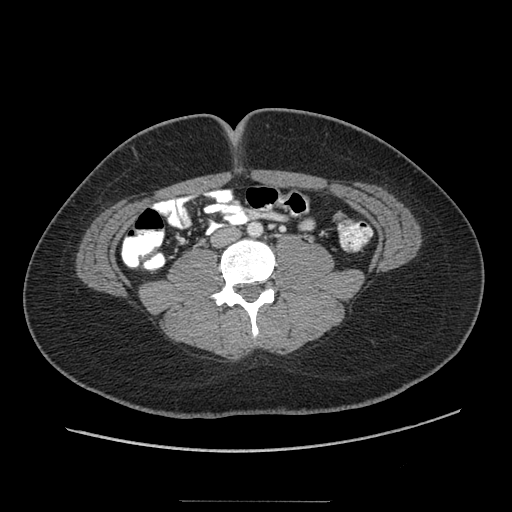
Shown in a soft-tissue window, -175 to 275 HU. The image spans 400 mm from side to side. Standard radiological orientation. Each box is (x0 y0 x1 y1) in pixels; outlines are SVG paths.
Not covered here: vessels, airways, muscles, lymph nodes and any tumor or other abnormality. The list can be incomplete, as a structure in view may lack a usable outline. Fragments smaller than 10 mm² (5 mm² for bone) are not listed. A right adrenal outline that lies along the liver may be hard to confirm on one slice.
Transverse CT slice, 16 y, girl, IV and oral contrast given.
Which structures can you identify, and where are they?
Small bowel at outline M187 195L197 196L188 206L191 217V225L187 228H179L170 225L163 213L153 205L154 203L159 201Z; outline M220 189L232 190L237 200L244 207L250 210L255 212H279L289 216V219L286 222L269 219H255L236 225L221 227L209 235H205L210 220L215 222H219L221 220L216 213L206 214L202 211V208L214 203L217 200L214 197L205 196L204 194L206 192Z; outline M304 218H310L313 221L314 227L311 231H302L298 228L300 221Z; area 16.8 cm². Large bowel at outline M146 207L155 209L162 217L165 226V234L160 247L164 262L159 268L153 271H142L132 268L128 266L122 258L124 237L138 214Z; outline M264 185L276 187L285 194L294 190L300 191L309 199L308 211L302 215L294 216L283 207H274L265 210H256L249 207L243 196L244 190L251 186Z; outline M339 213H342L353 220L363 221L370 227L372 231V236L370 240L359 250L354 252H348L344 250L342 247L337 232V219Z; area 28.2 cm². Bone at outline M240 241L266 245L272 252L276 264L264 280H257L253 283H237L232 286L234 292L249 303L254 302L266 290H273V300L262 304L258 308L256 314L258 332L256 334L252 333L250 317L240 304L235 303L230 306L224 302L218 305L216 298L213 296L226 285L219 268L222 255L230 246Z. The body surface (skin) is at outline M264 108L313 112L361 128L416 164L456 204L475 234L484 274L479 312L461 348L433 374L392 397L364 407L329 413L176 419L131 409L71 381L39 350L24 313V281L28 265L56 213L90 172L135 134L161 122L194 114H208L232 124Z.